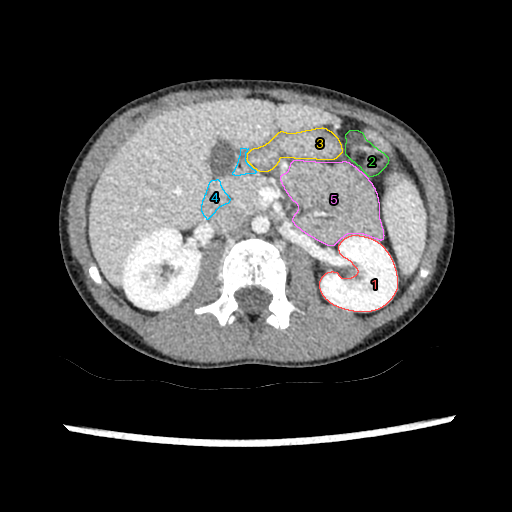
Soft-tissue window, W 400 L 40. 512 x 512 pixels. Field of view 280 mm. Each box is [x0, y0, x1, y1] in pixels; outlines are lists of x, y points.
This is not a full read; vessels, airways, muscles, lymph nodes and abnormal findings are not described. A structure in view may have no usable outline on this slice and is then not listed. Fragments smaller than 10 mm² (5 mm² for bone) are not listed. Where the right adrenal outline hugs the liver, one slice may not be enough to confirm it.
Transverse CT slice, 10-year-old female, with intravenous contrast.
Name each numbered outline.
1: left kidney
2: large intestine
3: stomach
4: duodenum
5: small intestine
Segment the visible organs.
- Liver: outline 230,98 313,105 335,114 340,121 291,132 280,129 264,143 253,147 235,146 225,136 218,136 207,150 209,178 199,205 201,219 188,229 164,225 137,237 123,260 120,285 114,287 96,260 89,235 93,193 108,160 134,131 154,116 188,104
- Right kidney: outline 163,227 175,228 182,242 199,250 202,259 195,284 187,296 172,307 152,311 137,306 129,299 122,288 122,271 132,246 145,234
- Duodenum: outline 216,179 220,181 222,188 228,195 230,200 228,203 220,206 208,219 206,219 201,211 201,204 209,182 211,180; outline 240,148 248,148 245,153 245,160 256,171 255,173 246,173 240,175 232,174 238,161
- Gallbladder: [208, 137, 238, 178]
- Pancreas: [221, 175, 266, 214]
- Spinal canal: [234, 285, 272, 312]
- Stomach: outline 322,127 331,131 341,144 342,152 334,159 281,157 277,164 268,171 259,171 247,161 247,153 251,149 264,145 280,131 295,133
- Small intestine: outline 293,160 346,161 361,171 377,193 383,239 348,233 334,245 327,245 297,227 292,218 298,206 280,180
- Left kidney: outline 351,235 364,236 377,241 393,261 397,275 397,289 392,298 378,309 371,311 344,309 330,303 320,291 319,281 327,272 337,272 342,278 350,278 357,273 357,269 338,250 340,242
- Large intestine: outline 349,130 358,130 362,132 368,141 388,157 388,163 378,174 368,176 345,154 345,134
- Spleen: outline 365,128 381,134 392,145 402,171 414,183 423,204 426,216 424,244 419,261 409,276 403,275 400,269 382,213 385,182 393,167 392,160 367,138
- Bones: [89, 266, 100, 282]; outline 249,239 260,239 275,246 284,262 285,297 294,309 289,313 289,324 283,329 276,328 267,321 273,313 269,309 273,295 266,287 254,282 240,286 233,293 237,308 230,314 233,317 230,323 227,321 222,325 211,312 199,314 195,311 197,308 214,303 221,296 223,279 220,274 223,260 233,245
- Skin surface: outline 228,78 298,82 353,96 404,122 424,140 437,158 453,205 451,254 441,282 426,305 387,339 350,357 311,367 258,364 186,367 155,359 130,347 111,333 81,298 64,262 59,217 66,179 86,142 110,115 141,96 183,82